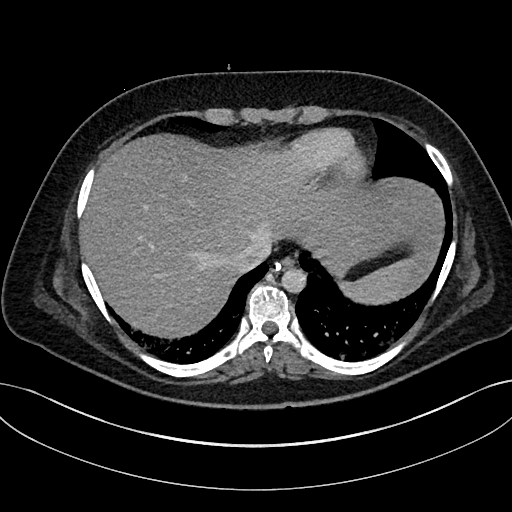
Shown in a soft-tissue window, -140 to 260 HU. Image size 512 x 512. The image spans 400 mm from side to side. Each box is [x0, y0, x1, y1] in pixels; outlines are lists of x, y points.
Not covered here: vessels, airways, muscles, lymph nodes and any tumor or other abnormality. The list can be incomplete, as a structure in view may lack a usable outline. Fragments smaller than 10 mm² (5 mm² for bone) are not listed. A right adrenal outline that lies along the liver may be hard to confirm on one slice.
Transverse CT slice, male aged 15, contrast given.
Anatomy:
- Vertebral canal: [262, 321, 278, 335]
- Right lung: outline 261,264 267,266 267,270 262,277 256,281 248,281 247,288 238,295 239,301 243,307 241,312 239,311 232,316 239,320 234,331 227,340 211,354 206,356 202,354 199,360 194,360 192,357 191,347 182,351 178,344 186,338 195,337 208,326 226,305 236,283; outline 189,119 194,119 197,121 201,121 203,123 210,124 216,128 203,129 185,120
- Left lung: outline 376,119 394,126 414,140 439,171 449,197 451,238 431,292 421,305 416,301 413,303 417,316 404,331 398,328 396,321 390,324 388,336 382,338 374,326 371,336 376,341 370,349 356,351 345,337 346,347 326,353 310,340 296,314 296,303 303,290 311,288 315,281 327,275 348,301 347,307 353,304 379,309 391,306 412,295 428,280 438,262 446,235 444,202 434,187 405,175 375,176 378,151
- Heart: outline 334,127 347,131 366,158 367,172 357,182 332,184 318,181 296,166 285,153 286,147 304,134
- Esophagus: [270, 260, 284, 274]
- Liver: outline 156,133 191,138 213,147 249,146 274,139 279,141 285,157 295,167 321,184 343,186 392,178 422,182 432,189 443,210 444,232 437,257 424,280 402,297 415,266 411,252 404,247 391,248 366,259 338,280 297,241 278,239 271,243 271,252 266,258 235,279 226,300 204,327 177,337 143,331 124,320 106,301 86,260 83,228 90,190 103,164 130,140
- Spleen: outline 405,259 413,261 411,271 400,294 390,301 382,303 362,303 355,301 349,298 339,285 341,281 354,283 377,270
- Bone: outline 91,170 93,171 92,183 89,189 84,208 81,214 78,216 78,198 80,190 85,177; outline 83,264 87,266 95,280 103,300 105,311 109,319 106,318 98,307 86,285 86,282 82,274; outline 266,286 274,287 285,295 289,313 286,327 297,342 302,344 302,340 292,327 294,319 303,339 329,358 344,362 362,362 402,345 395,355 371,371 343,374 325,368 302,355 301,349 290,341 274,341 273,337 279,328 274,321 267,319 261,325 261,331 267,339 255,341 241,353 237,349 232,357 203,373 174,376 160,371 143,359 143,355 179,365 201,362 229,346 237,338 244,319 247,327 239,339 241,341 253,327 249,316 251,295 257,288; [264, 346, 272, 361]; outline 427,145 435,148 445,160 451,174 451,181 449,183 431,158 426,147; outline 452,243 454,243 455,245 455,250 451,266 439,291 434,296 440,272 448,253 448,250
- Body surface (skin): outline 226,70 340,70 371,74 415,90 444,111 475,149 510,212 511,330 378,391 334,403 281,409 218,409 157,399 71,365 13,333 1,317 1,280 36,193 71,135 107,102 137,86 171,76